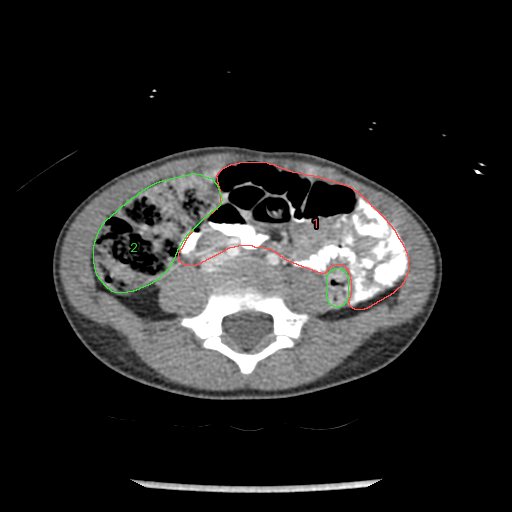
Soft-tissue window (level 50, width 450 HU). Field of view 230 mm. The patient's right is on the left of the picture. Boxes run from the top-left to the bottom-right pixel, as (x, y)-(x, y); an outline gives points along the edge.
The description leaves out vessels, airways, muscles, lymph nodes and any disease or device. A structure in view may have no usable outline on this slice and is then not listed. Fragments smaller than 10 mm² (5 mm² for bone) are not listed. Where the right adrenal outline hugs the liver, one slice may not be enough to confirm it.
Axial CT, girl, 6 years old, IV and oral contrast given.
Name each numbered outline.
1: small intestine
2: large intestine
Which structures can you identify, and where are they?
Large intestine: outline (191, 173) (214, 180) (222, 198) (220, 205) (186, 236) (170, 267) (158, 279) (133, 291) (111, 291) (96, 275) (93, 263) (93, 245) (101, 225) (148, 186); (326, 268)-(348, 307)
Small intestine: outline (239, 162) (267, 162) (356, 190) (387, 220) (405, 247) (408, 272) (402, 285) (371, 306) (354, 309) (348, 302) (350, 275) (340, 264) (320, 273) (288, 261) (270, 249) (251, 245) (230, 247) (196, 265) (182, 264) (178, 260) (178, 252) (186, 238) (219, 205) (217, 173)
Bones: outline (236, 294) (242, 298) (246, 294) (253, 294) (263, 300) (276, 297) (292, 313) (306, 316) (299, 335) (290, 339) (293, 342) (290, 347) (280, 348) (260, 359) (251, 372) (246, 374) (228, 356) (204, 347) (204, 340) (190, 327) (182, 325) (184, 318) (199, 315) (207, 306) (211, 296) (235, 297) with a hole (242, 304) (269, 313) (274, 319) (276, 340) (257, 354) (239, 354) (223, 344) (218, 337) (222, 332) (222, 318) (238, 310)
Skin surface: outline (205, 147) (233, 148) (257, 155) (316, 156) (383, 186) (419, 215) (439, 249) (441, 282) (425, 324) (396, 358) (363, 377) (302, 395) (224, 400) (181, 395) (138, 382) (107, 366) (83, 344) (64, 314) (54, 284) (53, 257) (64, 224) (88, 196) (115, 177) (164, 156)